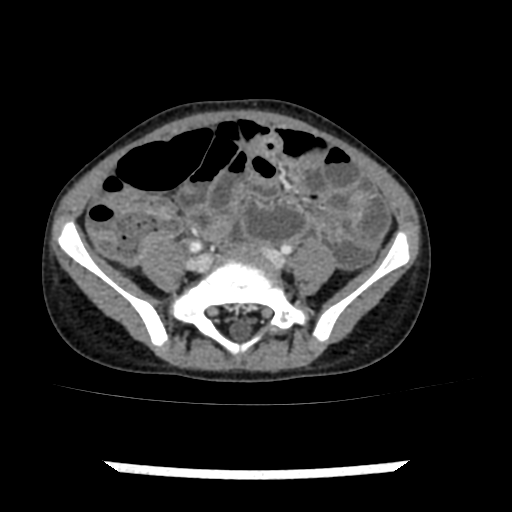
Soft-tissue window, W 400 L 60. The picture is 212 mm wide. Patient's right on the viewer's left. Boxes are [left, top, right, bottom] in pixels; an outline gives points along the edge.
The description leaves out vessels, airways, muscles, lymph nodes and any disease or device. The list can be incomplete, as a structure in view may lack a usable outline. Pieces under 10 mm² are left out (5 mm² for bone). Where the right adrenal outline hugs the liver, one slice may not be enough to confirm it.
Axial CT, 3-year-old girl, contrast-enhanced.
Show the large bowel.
Outline 198,126 213,130 202,161 181,185 154,194 165,196 177,205 184,230 175,237 149,235 141,246 137,264 130,268 97,251 86,232 86,209 102,180 109,174 115,175 117,158 142,142; [237, 117, 261, 142].
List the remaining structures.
- Small bowel: outline 228,119 235,120 244,144 251,142 265,125 271,124 319,134 350,154 379,189 391,215 381,245 368,265 356,271 341,269 330,250 314,237 279,247 244,242 222,248 198,232 182,212 176,194 208,155 216,123
- Bone: outline 69,222 73,223 85,250 98,268 124,291 136,298 146,301 155,310 167,336 160,345 156,345 152,342 144,321 132,304 98,275 76,261 59,244 58,238 61,235 64,226; outline 231,262 260,271 272,288 281,290 285,299 301,311 304,315 303,323 295,321 290,326 281,328 271,322 274,311 262,303 230,302 209,305 203,310 203,314 224,338 239,346 257,338 244,350 240,349 234,353 193,323 174,315 174,304 177,300 218,268; outline 400,232 406,237 409,255 408,260 404,264 389,271 372,282 359,293 340,312 328,337 324,340 318,339 314,335 314,331 322,314 355,291 376,271 388,254
- Body surface (skin): outline 246,99 280,100 323,117 382,158 411,188 427,224 431,259 425,297 410,331 391,352 360,369 260,383 213,382 133,373 101,365 83,356 64,340 54,326 42,288 44,234 58,195 84,166 153,116 193,102